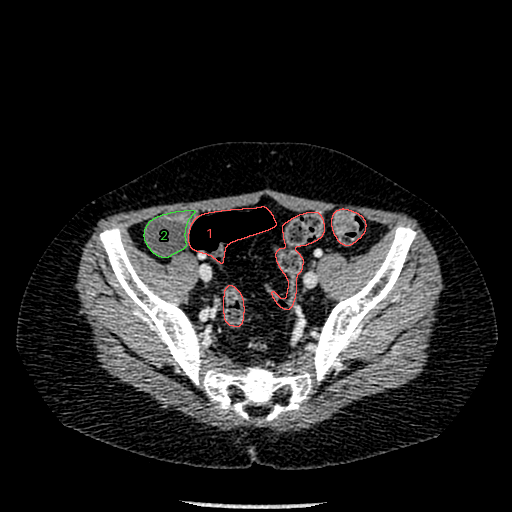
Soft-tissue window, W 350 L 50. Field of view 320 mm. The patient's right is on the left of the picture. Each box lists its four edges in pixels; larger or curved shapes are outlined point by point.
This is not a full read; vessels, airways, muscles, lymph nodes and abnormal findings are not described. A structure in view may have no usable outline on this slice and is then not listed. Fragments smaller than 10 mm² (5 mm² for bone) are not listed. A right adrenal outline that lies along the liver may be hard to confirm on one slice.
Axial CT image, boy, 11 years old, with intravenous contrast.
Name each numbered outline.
1: large intestine
2: small intestine
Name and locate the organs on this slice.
| Label | Position |
|---|---|
| Small intestine | outline (184, 210) (195, 211) (188, 220) (185, 228) (184, 235) (186, 246) (168, 257) (161, 257) (153, 253) (147, 246) (143, 236) (144, 229) (148, 222) (162, 214); about 6.6 cm² on this slice |
| Large intestine | outline (261, 206) (266, 207) (271, 212) (276, 225) (268, 230) (228, 244) (225, 248) (222, 263) (210, 255) (190, 247) (188, 233) (191, 223) (197, 216) (214, 211); outline (228, 285) (234, 286) (240, 292) (243, 299) (243, 320) (239, 326) (229, 325) (224, 319) (223, 296) (224, 290); outline (306, 212) (318, 212) (321, 215) (324, 223) (324, 232) (317, 240) (295, 248) (302, 257) (303, 264) (296, 278) (296, 293) (293, 304) (289, 309) (284, 309) (276, 303) (271, 294) (274, 291) (281, 298) (284, 298) (288, 287) (288, 281) (276, 261) (275, 253) (279, 248) (285, 246) (282, 225) (291, 218); outline (342, 208) (358, 213) (363, 217) (366, 224) (365, 231) (361, 237) (350, 245) (344, 245) (340, 243) (334, 235) (331, 226) (331, 218) (333, 213) (336, 210); about 27.4 cm² on this slice |
| Skeleton | outline (113, 229) (119, 231) (127, 258) (141, 282) (154, 295) (175, 305) (190, 323) (199, 347) (198, 383) (176, 361) (163, 332) (131, 298) (116, 277) (100, 238) (103, 232); outline (210, 370) (215, 370) (225, 375) (243, 374) (246, 376) (253, 370) (263, 370) (271, 373) (274, 378) (295, 377) (304, 372) (309, 376) (311, 392) (305, 400) (296, 403) (298, 405) (297, 408) (287, 409) (291, 403) (290, 400) (293, 394) (293, 389) (289, 383) (280, 385) (274, 389) (265, 401) (252, 400) (241, 387) (244, 385) (243, 383) (229, 383) (225, 388) (229, 404) (227, 407) (223, 407) (220, 401) (214, 399) (201, 387) (206, 374); left=235, top=404, right=247, bottom=417; left=268, top=406, right=282, bottom=419; outline (400, 227) (408, 228) (415, 234) (397, 279) (391, 289) (360, 320) (336, 353) (331, 365) (322, 377) (317, 379) (314, 359) (320, 350) (319, 339) (327, 319) (340, 302) (358, 293) (374, 277) (385, 261) (396, 230) |
| Outer skin contour | outline (232, 141) (301, 142) (346, 154) (427, 202) (459, 234) (485, 280) (497, 332) (477, 383) (459, 410) (435, 436) (368, 459) (317, 469) (279, 470) (261, 465) (209, 469) (167, 463) (112, 447) (72, 429) (49, 406) (22, 359) (16, 328) (24, 290) (50, 242) (80, 209) (99, 196) (188, 150) |